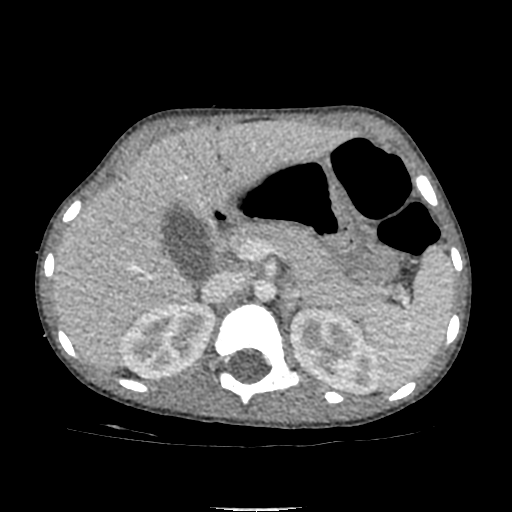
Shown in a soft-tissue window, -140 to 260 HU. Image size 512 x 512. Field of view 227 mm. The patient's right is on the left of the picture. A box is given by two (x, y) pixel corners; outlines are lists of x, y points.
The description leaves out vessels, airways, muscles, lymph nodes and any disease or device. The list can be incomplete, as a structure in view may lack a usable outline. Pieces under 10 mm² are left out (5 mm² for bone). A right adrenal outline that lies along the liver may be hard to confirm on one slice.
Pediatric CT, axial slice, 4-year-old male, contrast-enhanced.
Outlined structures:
| Structure | Location |
|---|---|
| Liver | outline (256, 121) (327, 126) (357, 133) (339, 140) (321, 155) (289, 161) (255, 175) (236, 188) (222, 204) (208, 211) (202, 212) (177, 202) (165, 206) (156, 224) (158, 243) (173, 268) (193, 289) (193, 295) (186, 301) (139, 314) (121, 337) (119, 366) (112, 370) (99, 368) (77, 348) (58, 315) (55, 268) (66, 230) (90, 201) (116, 183) (144, 152) (162, 138) (201, 127) (219, 129) |
| Right kidney | outline (180, 304) (200, 304) (213, 313) (213, 326) (202, 352) (188, 366) (168, 376) (147, 377) (133, 371) (121, 356) (122, 341) (129, 327) (150, 311) |
| Gallbladder | outline (174, 204) (187, 206) (196, 212) (204, 221) (211, 235) (214, 247) (213, 272) (201, 284) (194, 284) (187, 280) (162, 247) (159, 237) (160, 217) (167, 207) |
| Duodenum | (205, 207)-(238, 251) |
| Stomach | outline (305, 159) (320, 160) (329, 172) (355, 228) (356, 246) (351, 251) (343, 253) (335, 250) (300, 225) (247, 221) (229, 210) (228, 199) (246, 183) (274, 168) |
| Spinal canal | (228, 350)-(267, 382) |
| Pancreas | outline (243, 223) (281, 224) (301, 228) (319, 242) (331, 265) (343, 277) (356, 285) (389, 288) (393, 294) (389, 299) (355, 316) (309, 305) (302, 298) (288, 258) (279, 246) (257, 238) (247, 239) (236, 249) (232, 246) |
| Left kidney | outline (307, 308) (337, 313) (360, 328) (377, 361) (378, 383) (373, 391) (353, 393) (337, 389) (320, 381) (301, 366) (292, 347) (290, 325) (293, 317) |
| Large intestine | outline (356, 135) (365, 136) (403, 158) (415, 194) (427, 205) (441, 227) (441, 240) (427, 247) (419, 257) (404, 255) (380, 243) (374, 228) (349, 206) (342, 195) (327, 157) (333, 147) |
| Small intestine | outline (362, 231) (370, 233) (380, 245) (393, 252) (399, 259) (399, 271) (386, 283) (370, 285) (352, 281) (339, 272) (330, 259) (329, 252) (331, 250) (339, 254) (352, 252) (358, 246) (359, 234) |
| Spleen | outline (432, 247) (444, 253) (453, 277) (453, 297) (445, 331) (436, 351) (417, 373) (397, 386) (383, 389) (378, 359) (362, 327) (362, 317) (380, 304) (402, 308) (410, 306) (414, 300) (416, 274) (424, 254) |
| Skeleton | (47, 254)-(54, 276); (58, 331)-(75, 356); (64, 202)-(80, 221); (119, 379)-(146, 392); outline (242, 306) (260, 306) (270, 313) (281, 337) (283, 360) (288, 370) (294, 372) (299, 378) (296, 384) (283, 389) (254, 393) (245, 403) (240, 395) (222, 387) (221, 375) (227, 373) (243, 384) (252, 384) (270, 372) (271, 364) (261, 351) (253, 347) (244, 347) (223, 356) (217, 351) (215, 345) (225, 317); (325, 391)-(343, 403); (389, 382)-(415, 400); (416, 175)-(436, 205); (446, 315)-(459, 343); (451, 248)-(459, 270) |
| Outer skin contour | outline (332, 105) (368, 108) (397, 123) (433, 172) (457, 222) (469, 259) (469, 318) (459, 351) (442, 378) (422, 397) (390, 415) (362, 425) (327, 429) (274, 429) (159, 415) (114, 401) (79, 380) (58, 357) (44, 332) (36, 302) (36, 261) (54, 213) (114, 143) (140, 120) (165, 110) |